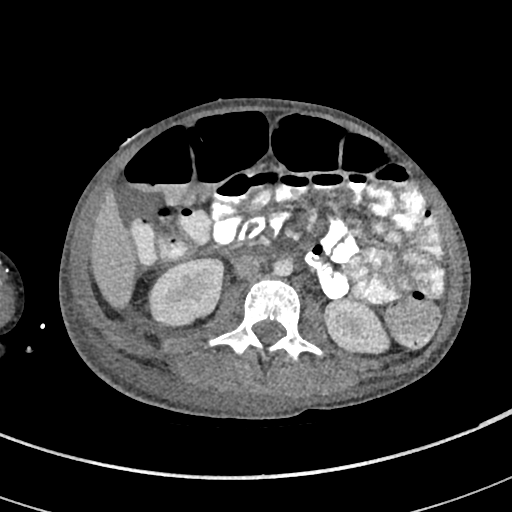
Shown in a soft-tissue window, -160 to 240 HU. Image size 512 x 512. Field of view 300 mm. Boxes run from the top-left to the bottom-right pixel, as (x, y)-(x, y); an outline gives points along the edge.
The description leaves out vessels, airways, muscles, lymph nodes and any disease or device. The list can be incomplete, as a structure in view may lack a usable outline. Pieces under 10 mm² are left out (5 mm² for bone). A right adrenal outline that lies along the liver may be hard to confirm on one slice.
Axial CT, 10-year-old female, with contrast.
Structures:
Liver: outline (110, 190) (115, 197) (117, 214) (131, 238) (136, 260) (133, 289) (128, 303) (122, 308) (113, 306) (105, 298) (92, 266) (92, 244) (96, 222) (103, 200). The large intestine is at outline (250, 109) (262, 111) (270, 127) (273, 119) (284, 112) (305, 112) (326, 118) (375, 139) (387, 149) (391, 158) (369, 174) (358, 171) (295, 172) (287, 170) (276, 160) (270, 144) (267, 153) (256, 164) (228, 176) (211, 190) (203, 208) (212, 223) (212, 238) (204, 249) (173, 263) (150, 267) (141, 265) (130, 230) (132, 221) (137, 216) (150, 215) (164, 204) (165, 199) (158, 190) (144, 192) (128, 185) (121, 173) (126, 162) (146, 142) (174, 124) (216, 113); outline (411, 291) (425, 292) (440, 313) (440, 320) (435, 333) (424, 346) (418, 349) (411, 349) (400, 345) (393, 337) (384, 319) (384, 312) (387, 307). Right kidney: outline (199, 258) (216, 258) (223, 264) (223, 281) (215, 308) (190, 325) (167, 327) (159, 324) (152, 317) (149, 306) (153, 285) (173, 266). Small intestine: outline (269, 154) (284, 170) (302, 175) (352, 172) (370, 176) (392, 161) (405, 164) (437, 222) (445, 264) (443, 297) (434, 299) (426, 291) (413, 288) (385, 306) (376, 308) (348, 296) (333, 299) (326, 296) (316, 270) (304, 259) (328, 228) (324, 210) (313, 204) (302, 206) (289, 217) (276, 239) (260, 234) (254, 240) (228, 245) (216, 243) (213, 240) (214, 222) (205, 208) (213, 190) (230, 177) (254, 168). Left kidney at outline (339, 298) (348, 298) (360, 302) (375, 313) (390, 338) (390, 348) (387, 352) (380, 354) (352, 353) (341, 348) (332, 340) (326, 327) (324, 311) (329, 302). The bones are at outline (264, 280) (279, 281) (294, 290) (299, 302) (297, 332) (303, 340) (318, 348) (321, 351) (320, 354) (306, 349) (294, 358) (284, 348) (271, 350) (270, 348) (287, 332) (275, 317) (271, 319) (269, 316) (251, 326) (251, 330) (261, 344) (260, 347) (249, 344) (240, 353) (226, 343) (210, 344) (211, 340) (232, 332) (241, 324) (244, 319) (247, 295) (255, 284). The skin surface is at (1, 254)-(23, 354); outline (266, 98) (319, 106) (350, 115) (390, 140) (429, 177) (453, 213) (469, 256) (469, 300) (459, 331) (447, 352) (426, 374) (383, 397) (348, 407) (314, 410) (279, 420) (212, 419) (169, 411) (133, 399) (109, 385) (85, 363) (64, 325) (58, 279) (66, 232) (76, 204) (98, 170) (136, 134) (211, 102).